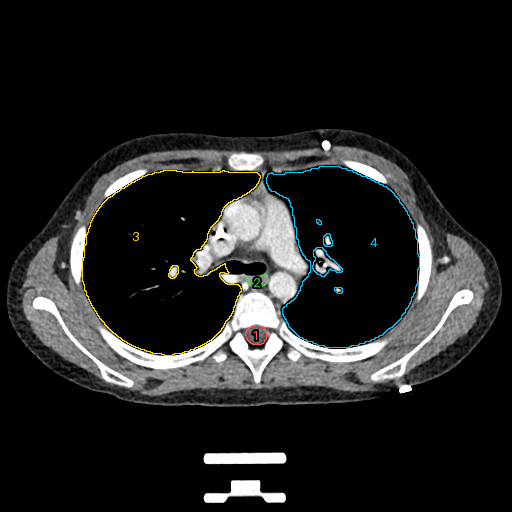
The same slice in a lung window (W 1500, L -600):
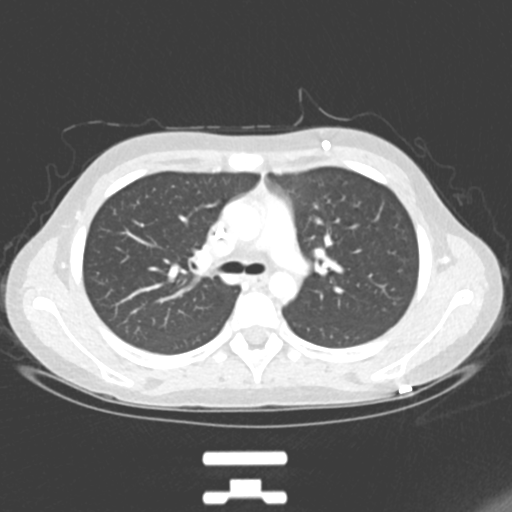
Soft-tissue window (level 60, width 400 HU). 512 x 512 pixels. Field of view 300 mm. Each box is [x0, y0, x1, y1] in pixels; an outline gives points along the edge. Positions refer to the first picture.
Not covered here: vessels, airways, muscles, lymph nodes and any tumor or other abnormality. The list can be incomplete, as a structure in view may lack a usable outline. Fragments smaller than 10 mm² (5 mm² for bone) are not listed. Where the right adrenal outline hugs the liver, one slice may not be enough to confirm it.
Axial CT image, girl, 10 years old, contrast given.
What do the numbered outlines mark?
1: vertebral canal
2: esophagus
3: right lung
4: left lung
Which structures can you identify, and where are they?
- Vertebral canal: [245, 325, 266, 344]
- Right lung: outline 163,170 224,170 257,172 260,175 253,189 223,208 206,241 190,259 197,267 194,272 199,276 225,263 229,272 221,272 220,277 226,283 238,284 241,288 233,311 211,340 172,355 140,349 113,333 92,307 82,281 86,234 98,208 131,182 with a hole 173,265 178,267 178,272 171,278 168,274; area 76.7 cm²
- Left lung: outline 319,166 346,168 386,186 407,211 417,239 417,284 405,312 382,335 349,347 325,347 307,341 288,326 282,314 282,308 296,296 308,275 310,262 298,245 288,199 271,191 266,177 271,172 302,172 with a hole 327,233 332,241 330,246 323,243 with a hole 317,247 321,247 342,270 337,272 330,268 323,276 318,274 312,267 315,260 313,251; area 65.6 cm²
- Esophagus: [245, 274, 267, 287]
- Bone: outline 39,296 47,298 54,303 65,326 84,348 104,365 130,379 133,383 130,386 128,386 106,380 102,376 102,373 97,364 70,339 57,318 51,312 43,309 36,309 33,306 33,301; [70, 228, 85, 282]; outline 227,325 231,331 229,336 204,358 198,359 184,366 165,369 148,367 129,360 118,353 107,342 100,330 101,328 104,329 123,343 142,352 158,356 176,356 190,352 209,343 220,335; outline 138,170 144,170 144,173 112,193 108,195 105,194 106,190 115,181 127,174; [214, 354, 225, 361]; [230, 154, 261, 169]; outline 238,333 241,334 247,344 247,348 251,351 263,350 271,334 273,333 282,342 280,348 262,370 259,381 257,382 255,381 254,375 249,366 232,349 230,345 230,342; [232, 292, 279, 330]; outline 283,323 286,328 296,337 310,344 328,349 347,349 376,342 385,343 374,354 354,361 332,362 318,357 308,356 299,350 296,351 299,354 298,358 293,360 288,355 295,348 280,334 280,328; outline 347,161 357,162 373,168 384,177 385,181 383,182 376,180 353,169 345,163; outline 464,289 468,289 473,294 471,301 469,303 460,304 456,306 448,314 441,327 428,341 409,358 406,362 405,368 401,375 385,377 376,380 371,378 371,376 377,371 396,362 421,343 440,322 455,294; [401, 385, 410, 390]; [418, 227, 431, 298]
- Body surface (skin): outline 318,128 362,132 396,148 415,165 447,211 493,256 501,280 499,309 481,340 452,369 433,379 413,384 414,393 410,396 394,389 378,399 352,403 252,407 145,405 93,391 61,377 18,336 6,307 10,271 18,255 44,227 80,177 110,149 134,138 166,132 273,137